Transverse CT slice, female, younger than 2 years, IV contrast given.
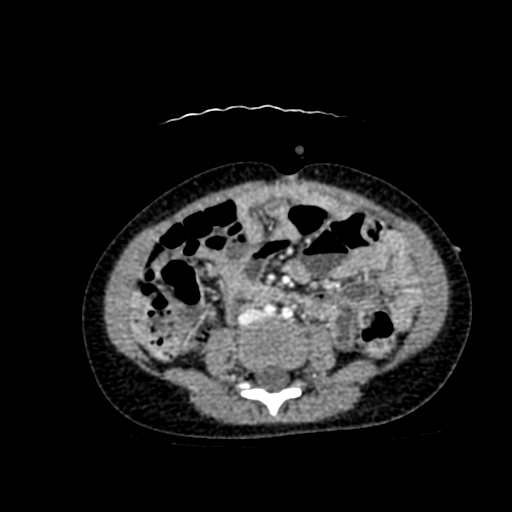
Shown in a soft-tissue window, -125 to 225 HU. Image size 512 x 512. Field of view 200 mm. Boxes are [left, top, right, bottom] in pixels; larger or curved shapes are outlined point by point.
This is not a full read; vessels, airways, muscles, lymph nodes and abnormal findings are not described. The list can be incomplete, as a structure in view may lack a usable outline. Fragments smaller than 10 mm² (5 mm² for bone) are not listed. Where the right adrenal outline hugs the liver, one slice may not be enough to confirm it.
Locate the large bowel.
Outline 233,197 242,199 249,208 242,232 222,254 200,257 195,261 204,310 213,324 207,347 198,355 161,363 139,344 130,324 129,306 138,275 154,242 169,226 215,202; [357, 300, 398, 358]; [382, 281, 399, 296].
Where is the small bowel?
Outline 305,195 323,196 365,210 387,230 402,235 423,289 408,330 395,322 386,304 402,289 402,284 395,278 384,280 375,297 365,297 359,302 350,349 338,347 329,327 309,315 296,301 250,306 233,315 225,314 216,264 245,232 250,212 253,211 261,220 263,232 268,234 278,220 267,213 264,206 274,200.
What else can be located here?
- Bone: outline 241,384 247,384 249,386 249,389 262,389 268,393 278,393 284,389 293,387 299,388 301,392 298,396 285,399 280,404 277,411 273,415 268,407 262,401 243,396 241,392 245,389 240,386
- Body surface (skin): outline 237,160 267,162 287,173 320,161 352,166 383,178 406,192 444,229 458,248 465,266 472,292 473,315 467,343 453,373 428,402 398,420 365,429 279,439 218,440 174,436 146,429 122,416 106,400 90,370 81,333 82,297 94,264 115,234 154,198 198,172